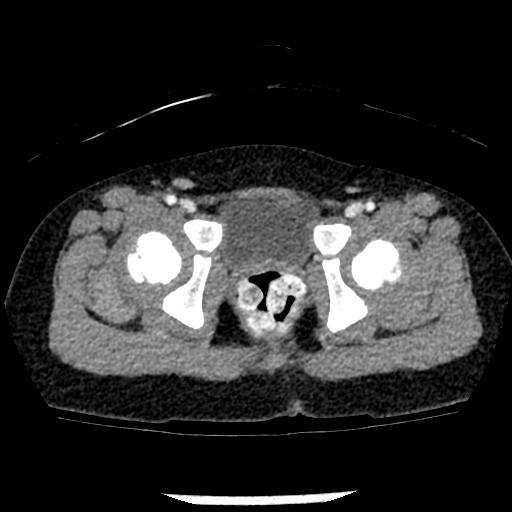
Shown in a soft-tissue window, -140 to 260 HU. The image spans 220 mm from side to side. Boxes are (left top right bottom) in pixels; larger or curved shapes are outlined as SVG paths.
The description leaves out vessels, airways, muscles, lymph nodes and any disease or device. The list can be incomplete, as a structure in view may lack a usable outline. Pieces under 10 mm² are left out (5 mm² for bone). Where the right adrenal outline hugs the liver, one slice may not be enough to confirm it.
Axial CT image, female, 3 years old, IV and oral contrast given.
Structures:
Right femoral head: (127 231 181 283)
Urinary bladder: outline M240 200L303 202L312 206L318 216L311 233V251L307 258L302 262L264 259L241 267H231L224 260L222 252L221 210L228 202Z
Rectum: outline M263 267H278L300 276L308 291L304 308L290 334L284 339L269 343L258 340L247 330L238 314L233 296L234 286L241 276Z
Left femoral head: (351 239 401 289)
Other bones: outline M197 254L210 258L211 264L201 296L203 323L201 326L193 328L167 313L162 308V304L164 298L168 294L185 284L190 279L194 267V257Z; (184 220 221 251); (314 224 351 254); outline M334 258L339 260V272L343 282L363 301L367 308V312L362 318L337 331H332L327 324L330 310V296L326 276L322 266L324 260Z
Skin surface: outline M248 144L298 147L417 178L455 194L485 218L510 249L507 298L510 303L484 369L464 398L447 407L398 417H288L245 424L113 420L65 411L45 398L22 358L4 306L14 269L36 227L64 199L115 174L207 150Z